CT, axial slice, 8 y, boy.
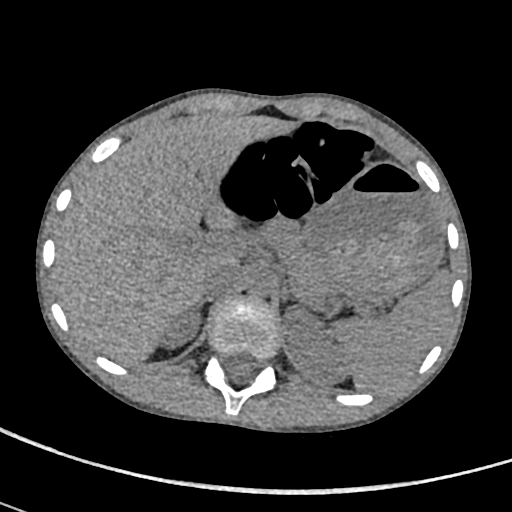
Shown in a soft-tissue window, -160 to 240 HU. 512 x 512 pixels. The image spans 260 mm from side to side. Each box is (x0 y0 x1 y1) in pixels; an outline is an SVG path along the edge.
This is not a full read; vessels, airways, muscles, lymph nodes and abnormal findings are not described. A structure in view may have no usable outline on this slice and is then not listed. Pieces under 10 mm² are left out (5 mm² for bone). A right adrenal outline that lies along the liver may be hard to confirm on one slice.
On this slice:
- Vertebral canal: (222 351 258 384)
- Liver: outline M183 116H261L296 123L258 133L235 148L222 164L203 206L199 225L204 231L250 232L259 241L257 256L219 293L206 292L172 317L161 331L153 351L142 361L125 366L90 347L68 322L56 281L58 234L74 194L95 170L148 128Z
- Spleen: outline M444 269L448 271L451 307L445 333L402 384L383 392L360 393L333 324L345 317L384 316Z
- Stomach: outline M385 159L406 167L430 191L445 221V244L430 275L393 297L368 302L354 297L329 276L310 250L304 226L315 210L343 190L361 171Z
- Pancreas: outline M276 220L299 223L303 242L311 259L336 287L363 304L383 303L387 307L382 312L372 315H326L297 297L290 288L289 276L280 271L277 256L264 234L265 227Z
- Large bowel: outline M307 120H322L362 130L375 139L377 151L352 179L297 219L275 216L252 225L207 229L201 222L202 217L218 176L231 155L257 136Z
- Right adrenal: (194 295 210 310)
- Left adrenal: (280 278 296 304)
- Right kidney: (161 311 200 346)
- Left kidney: outline M294 305L312 315L335 337L349 369V376L343 382L337 385L317 383L295 361L284 332L286 309Z
- Bone: (43 240 54 266); (51 304 67 329); (56 190 71 210); (92 138 119 161); (97 357 125 374); outline M212 358L217 361L223 372L224 383L235 392H240L250 387L256 380V378L268 367L273 370L275 382L270 389L250 395L240 405L237 413H227L226 400L222 391L207 380L205 372Z; (337 394 371 405); (417 162 439 191); (420 346 440 372); (447 224 458 248); (452 280 462 305)
- Body surface (skin): outline M202 88L270 95L328 93L350 98L381 112L403 127L425 147L440 167L459 208L469 245L471 286L467 312L459 339L439 373L420 392L387 415L352 429L315 434L268 433L157 416L127 405L98 386L68 358L50 333L36 287V242L44 208L55 185L79 154L115 123L155 102Z